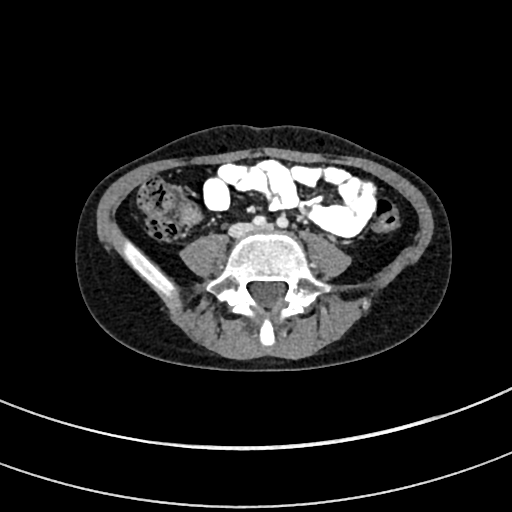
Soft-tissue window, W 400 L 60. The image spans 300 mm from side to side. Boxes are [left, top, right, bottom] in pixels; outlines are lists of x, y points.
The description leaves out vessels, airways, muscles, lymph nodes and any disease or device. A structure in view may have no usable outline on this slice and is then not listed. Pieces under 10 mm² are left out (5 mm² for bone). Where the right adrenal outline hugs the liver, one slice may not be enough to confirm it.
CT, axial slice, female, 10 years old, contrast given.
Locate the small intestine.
Outline 187,198 195,202 201,208 203,213 203,220 190,228 184,230 180,227 180,218 184,211; outline 270,158 286,168 295,165 337,167 373,182 376,187 374,210 361,231 350,238 340,237 323,229 295,207 269,211 266,198 261,193 238,191 232,186 228,187 230,205 226,211 207,209 202,195 203,183 214,176 221,165 253,165.
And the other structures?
- Large intestine: outline 154,175 159,175 166,182 177,186 185,195 184,207 178,221 179,235 177,238 167,242 160,241 147,232 145,223 147,215 138,208 136,203 136,194 140,186; outline 379,197 385,197 389,199 397,208 398,211 400,225 395,229 385,233 377,233 371,229 371,226 375,221 376,202
- Bones: outline 127,243 129,243 143,256 171,284 173,288 169,291 169,294 166,294 161,289 158,288 134,266 124,251; outline 268,234 286,235 291,238 300,248 311,276 329,289 326,290 324,286 300,277 294,288 296,294 301,290 305,296 318,293 308,305 302,307 303,311 282,317 282,310 289,305 285,299 289,289 288,283 283,280 251,280 245,287 255,303 249,306 252,314 237,313 225,299 218,298 225,290 238,290 239,282 235,277 229,275 209,289 207,287 224,272 233,250 244,238; [260, 320, 274, 345]
- Skin surface: outline 226,124 257,128 286,124 334,134 400,164 437,195 451,234 449,280 435,312 410,337 380,353 328,367 298,371 221,371 178,365 139,353 117,341 92,316 80,291 74,258 78,222 92,191 121,166 193,132